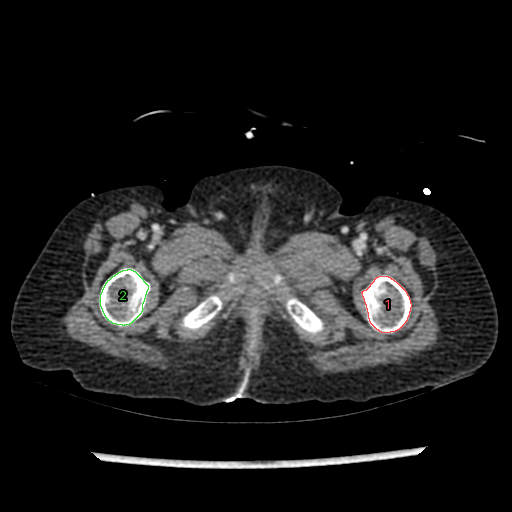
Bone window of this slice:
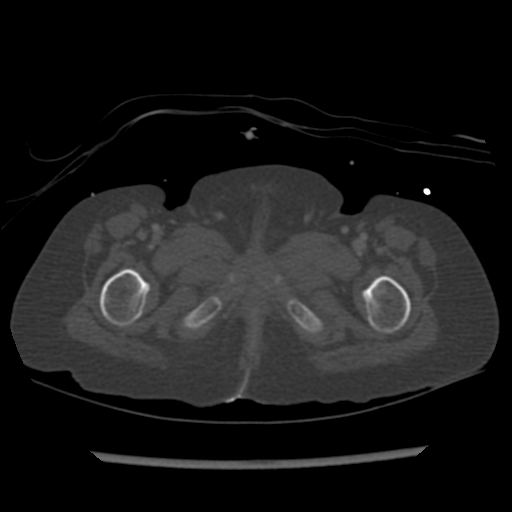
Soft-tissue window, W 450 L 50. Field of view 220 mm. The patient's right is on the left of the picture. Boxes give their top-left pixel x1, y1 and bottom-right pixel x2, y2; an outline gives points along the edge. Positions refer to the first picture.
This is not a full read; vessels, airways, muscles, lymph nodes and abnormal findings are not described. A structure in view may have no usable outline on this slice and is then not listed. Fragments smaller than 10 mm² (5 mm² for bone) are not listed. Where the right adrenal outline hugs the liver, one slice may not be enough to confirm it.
CT, axial slice, 2 y, boy, contrast-enhanced.
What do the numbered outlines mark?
1: left proximal femur
2: right proximal femur
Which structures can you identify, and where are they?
Right proximal femur at x1=99 y1=269 x2=148 y2=325; 3.8 cm². Left proximal femur: x1=361 y1=276 x2=411 y2=332; 3.8 cm². Other bones at outline [209, 296, 217, 297, 220, 300, 221, 307, 219, 312, 197, 328, 190, 328, 185, 326, 184, 318]; outline [292, 299, 304, 305, 319, 319, 321, 322, 321, 329, 315, 332, 308, 331, 299, 324, 295, 324, 288, 317, 286, 313, 286, 308, 288, 302]. The skin surface is at outline [266, 165, 288, 166, 314, 173, 328, 182, 353, 208, 377, 198, 397, 197, 425, 202, 448, 217, 473, 250, 495, 303, 497, 332, 484, 363, 466, 377, 445, 385, 369, 401, 287, 405, 234, 401, 199, 406, 172, 400, 98, 393, 65, 374, 39, 369, 23, 357, 12, 327, 16, 298, 47, 240, 75, 206, 96, 194, 129, 186, 153, 188, 166, 198, 178, 201, 212, 175].